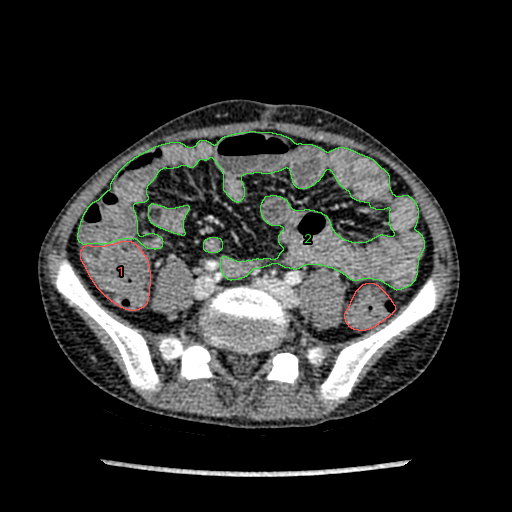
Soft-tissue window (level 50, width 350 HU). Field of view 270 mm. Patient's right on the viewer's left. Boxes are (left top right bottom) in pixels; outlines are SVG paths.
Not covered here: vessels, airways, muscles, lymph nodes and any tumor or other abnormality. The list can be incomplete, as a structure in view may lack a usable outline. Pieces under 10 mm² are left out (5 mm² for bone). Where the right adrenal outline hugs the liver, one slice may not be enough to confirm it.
Pediatric CT, axial slice, male aged 12, IV contrast given.
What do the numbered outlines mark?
1: large intestine
2: small intestine
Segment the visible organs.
- Small intestine: outline M249 131L281 134L297 144H312L327 152L344 147L373 159L388 173L392 193L408 195L417 205L418 217L414 228L422 235L424 248L418 260L415 280L396 290L378 279L352 280L320 264H306L293 269L272 263L231 280L222 274L219 265L222 256L237 261L274 259L283 249L278 242L283 228L267 223L261 215L260 205L265 196H280L295 210L321 212L339 236L352 242H365L380 234L392 236L394 233L388 224L390 209H375L368 202L352 198L329 169L306 188L293 184L286 167L271 173H246L241 176L244 196L236 202L223 190V174L211 157L200 159L193 167H165L147 186L148 199L133 205L138 234H157L163 241L160 248H147L134 238L102 244L78 241V228L87 207L110 188L117 172L134 157L169 142L192 147L199 140H206L214 145L224 136Z; (148 203 189 235); (203 237 222 252)
- Large intestine: outline M120 241H131L136 244L149 264L148 300L143 307L135 310L120 307L107 298L96 287L80 259V250L85 245L104 246Z; (344 283 395 330)
- Bones: outline M65 263L70 267L87 294L103 311L143 338L153 370L157 376V381L153 387L143 388L132 382L122 355L111 336L86 311L59 290L56 282L60 267Z; (182 345 211 379); (212 288 284 322); (268 353 297 383); outline M430 281L435 294L433 308L393 335L368 358L347 395L337 398L326 397L323 394L322 385L332 372L340 353L345 348L368 338L389 325L410 305Z
- Skin surface: outline M224 100L308 105L349 120L400 158L427 186L447 218L457 250L459 284L445 336L428 366L415 380L364 413L293 429H236L155 415L132 407L94 385L70 362L52 333L40 294L38 258L46 233L61 209L98 169L151 131L186 112Z